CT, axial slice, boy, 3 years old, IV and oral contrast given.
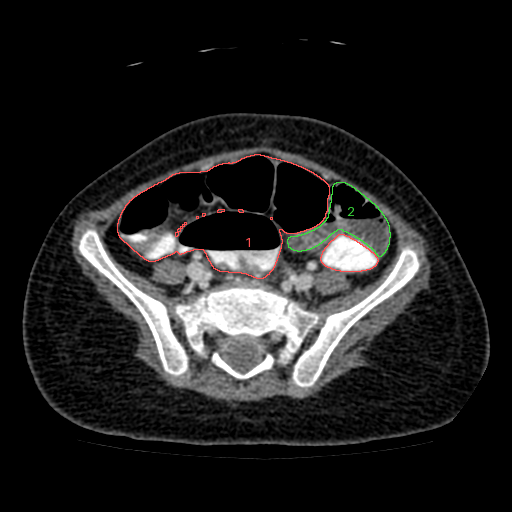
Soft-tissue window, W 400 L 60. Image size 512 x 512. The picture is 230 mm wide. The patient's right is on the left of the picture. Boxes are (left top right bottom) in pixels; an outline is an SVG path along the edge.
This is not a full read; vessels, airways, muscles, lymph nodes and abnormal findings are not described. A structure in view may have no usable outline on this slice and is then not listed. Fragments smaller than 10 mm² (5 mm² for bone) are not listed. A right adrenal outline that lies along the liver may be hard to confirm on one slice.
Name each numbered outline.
1: large intestine
2: small intestine
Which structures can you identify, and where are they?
| Organ or tissue | Where |
|---|---|
| Large intestine | outline M254 154L301 166L329 186L327 211L319 224L297 233L279 230L281 248L273 269L265 277L219 271L213 268L202 249L181 254L176 251L148 261L119 237L117 223L120 214L129 200L140 192L175 173L206 171L218 164L235 162Z; outline M338 234L349 236L373 252L378 259L376 265L370 269L361 271H340L325 266L320 260L322 251Z |
| Small intestine | outline M336 182H345L354 187L374 203L386 218L390 237L387 249L381 256H378L361 240L341 229L310 249L297 251L288 247V237L313 230L326 219L332 186Z |
| Bones | outline M88 231L95 232L110 261L134 287L164 306L171 332L186 357L187 366L183 372L175 374L163 367L152 331L138 307L82 254L79 247L80 242Z; outline M233 288L260 289L317 316L315 323L308 327L291 354L287 365L280 366V352L290 339L285 332L275 329L259 335L245 332L231 334L202 321L199 327L207 348V358L190 347L186 339V325L176 312L177 307L186 306L202 297L207 298L213 292Z; outline M215 353L235 372L241 375H244L252 370L260 364L268 355L271 356L273 361L269 368L263 369L252 376L240 378L232 375L217 365L212 358Z; outline M406 249L411 250L417 259L418 266L414 274L400 288L373 306L347 329L331 351L318 376L310 385H299L293 376L294 368L300 357L316 342L328 317L352 308L373 293L387 279L402 252Z |
| Skin surface | outline M232 112L299 115L338 126L391 160L440 216L481 298L489 332V353L483 371L463 404L445 423L415 435L350 446L208 447L138 441L96 433L69 421L46 401L26 360L22 314L30 271L51 225L85 186L155 137L198 118Z |